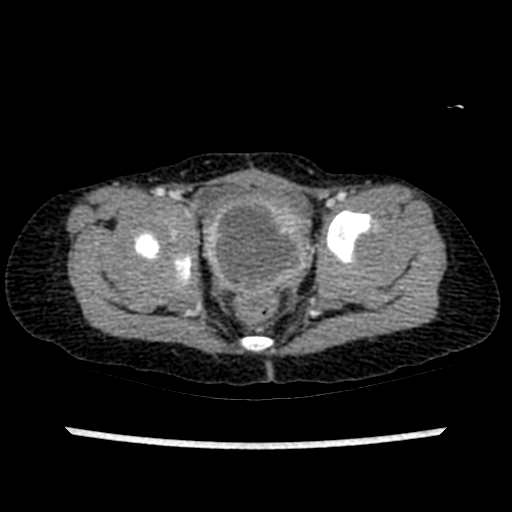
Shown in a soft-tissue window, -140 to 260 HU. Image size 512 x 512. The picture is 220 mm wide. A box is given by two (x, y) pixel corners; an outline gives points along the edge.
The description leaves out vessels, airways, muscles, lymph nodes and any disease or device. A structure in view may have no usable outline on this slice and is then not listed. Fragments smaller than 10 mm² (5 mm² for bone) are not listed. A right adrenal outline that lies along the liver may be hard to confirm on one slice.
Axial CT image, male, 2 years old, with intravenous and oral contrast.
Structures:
Right femoral head: (134, 233)-(160, 257). Urinary bladder: outline (211, 186) (240, 186) (248, 189) (257, 188) (278, 194) (291, 193) (304, 198) (307, 205) (302, 210) (280, 208) (262, 195) (251, 194) (237, 197) (223, 203) (209, 214) (201, 214) (196, 209) (194, 200) (195, 194) (201, 188). The prostate is at outline (250, 197) (265, 198) (299, 224) (307, 238) (309, 262) (305, 270) (289, 283) (238, 293) (216, 279) (206, 250) (205, 234) (211, 217) (219, 208). The rectum is at (232, 291)-(279, 332). The other bones are at (175, 257)-(190, 279); (242, 336)-(272, 349); (327, 210)-(370, 262). Skin surface at outline (220, 152) (286, 152) (336, 172) (396, 177) (434, 196) (463, 223) (489, 265) (499, 295) (499, 312) (493, 328) (472, 347) (370, 379) (336, 384) (228, 386) (194, 383) (83, 361) (35, 337) (18, 322) (1, 294) (1, 268) (20, 230) (44, 202) (81, 186) (196, 155).